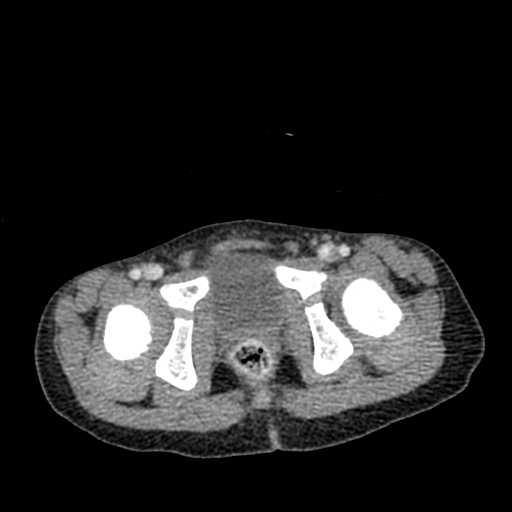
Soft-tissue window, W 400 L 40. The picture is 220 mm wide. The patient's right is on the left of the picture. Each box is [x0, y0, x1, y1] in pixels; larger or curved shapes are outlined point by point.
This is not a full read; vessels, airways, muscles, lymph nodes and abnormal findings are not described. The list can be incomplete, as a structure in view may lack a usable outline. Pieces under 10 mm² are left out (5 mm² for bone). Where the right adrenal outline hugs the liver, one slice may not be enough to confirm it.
Transverse CT slice, 2 y, boy, with intravenous and oral contrast.
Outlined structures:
| Label | Position |
|---|---|
| Urinary bladder | outline 241,253 264,256 273,265 285,301 283,318 273,329 252,334 230,333 221,325 216,315 212,269 221,258 |
| Rectum | [230, 339, 274, 388] |
| Right proximal femur | [104, 305, 150, 360] |
| Left proximal femur | [343, 278, 401, 337] |
| Other bones | [155, 318, 196, 390]; [160, 276, 208, 311]; outline 278,266 285,266 303,271 315,271 324,274 326,277 320,283 320,288 304,299 296,289 287,287 281,283 276,274 276,268; outline 317,303 322,304 327,318 349,340 353,349 337,369 326,374 321,374 314,368 314,339 305,312 307,307 311,307 |
| Skin surface | outline 242,219 395,234 431,248 459,283 483,335 483,352 468,382 454,396 426,411 345,443 305,451 217,458 137,451 106,443 61,416 42,390 34,353 38,324 52,295 67,281 87,270 202,226 |